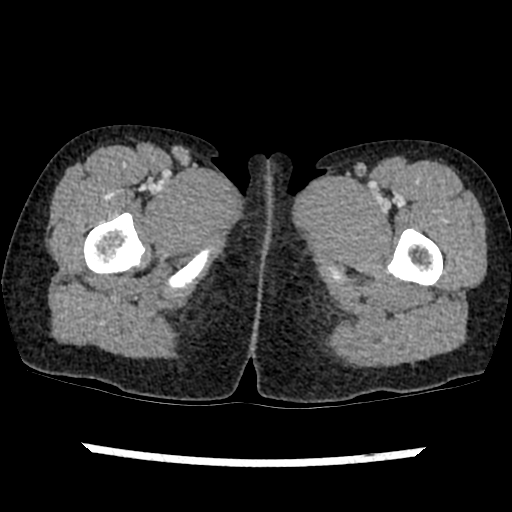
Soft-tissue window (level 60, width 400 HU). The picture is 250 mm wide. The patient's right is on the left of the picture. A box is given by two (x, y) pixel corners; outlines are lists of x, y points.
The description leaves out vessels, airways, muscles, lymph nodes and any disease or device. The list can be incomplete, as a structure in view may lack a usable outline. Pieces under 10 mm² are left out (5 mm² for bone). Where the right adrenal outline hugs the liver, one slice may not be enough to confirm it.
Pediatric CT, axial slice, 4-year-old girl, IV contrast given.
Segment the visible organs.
Right proximal femur at outline (125, 212) (131, 215) (134, 229) (145, 249) (140, 256) (139, 262) (121, 271) (107, 273) (93, 271) (86, 263) (84, 256) (84, 242) (87, 235) (96, 226) (112, 220). The left proximal femur is at (388, 228)-(442, 285). The other bones are at outline (204, 250) (208, 251) (207, 257) (203, 267) (198, 274) (191, 281) (187, 282) (182, 287) (172, 287) (169, 283) (170, 278). Outer skin contour at outline (112, 125) (154, 126) (195, 136) (213, 149) (221, 167) (234, 178) (242, 177) (257, 156) (274, 153) (287, 158) (295, 174) (304, 179) (329, 154) (381, 140) (425, 140) (462, 152) (488, 176) (510, 217) (510, 301) (486, 363) (473, 375) (432, 391) (413, 395) (378, 393) (330, 403) (276, 401) (264, 396) (248, 381) (221, 399) (174, 401) (135, 395) (94, 381) (47, 376) (35, 371) (20, 353) (1, 300) (1, 260) (24, 204) (53, 156) (80, 134).